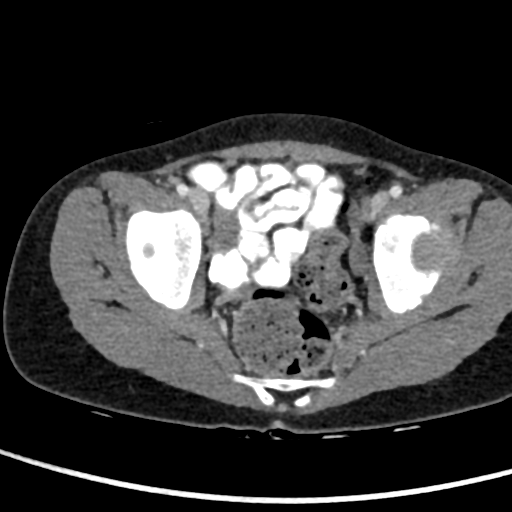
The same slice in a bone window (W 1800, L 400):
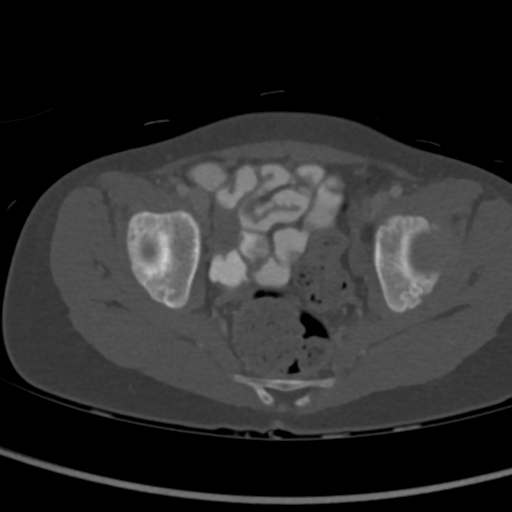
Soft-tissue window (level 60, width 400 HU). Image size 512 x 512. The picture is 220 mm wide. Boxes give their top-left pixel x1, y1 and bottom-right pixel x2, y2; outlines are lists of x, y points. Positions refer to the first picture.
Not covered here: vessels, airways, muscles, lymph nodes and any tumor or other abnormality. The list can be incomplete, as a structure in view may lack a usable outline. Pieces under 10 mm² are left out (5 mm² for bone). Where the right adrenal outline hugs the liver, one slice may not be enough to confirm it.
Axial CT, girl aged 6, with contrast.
Anatomy:
Small intestine: outline [205, 161, 232, 173, 243, 164, 257, 167, 275, 163, 292, 168, 315, 163, 326, 173, 341, 176, 344, 187, 336, 221, 309, 235, 302, 254, 290, 268, 286, 283, 254, 283, 233, 294, 208, 277, 212, 256, 235, 243, 240, 223, 233, 211, 219, 209, 214, 197, 187, 175, 192, 166]
Gonads (ovaries): outline [223, 211, 228, 211, 235, 217, 237, 222, 237, 233, 229, 246, 225, 249, 220, 250, 216, 247, 214, 243, 213, 224, 216, 216]; x1=349 y1=245 x2=367 y2=274
Rectum: outline [266, 286, 287, 288, 329, 326, 331, 354, 315, 372, 299, 377, 263, 375, 246, 366, 236, 352, 233, 329, 238, 310, 252, 289]
Large intestine: outline [325, 228, 335, 228, 347, 237, 348, 245, 339, 256, 339, 261, 354, 282, 354, 294, 352, 300, 347, 303, 327, 311, 317, 311, 307, 304, 303, 293, 295, 285, 292, 268, 306, 252, 312, 234]; outline [368, 172, 374, 174, 374, 179, 368, 189, 367, 217, 363, 224, 360, 226, 349, 226, 346, 223, 344, 216, 339, 212, 340, 206, 346, 196, 351, 196, 354, 198, 358, 197, 358, 190, 360, 184, 364, 175]
Bones: outline [177, 210, 188, 212, 198, 224, 200, 255, 187, 301, 174, 309, 152, 298, 135, 277, 126, 235, 130, 219, 138, 212]; outline [237, 376, 241, 376, 244, 378, 253, 378, 256, 380, 319, 381, 330, 379, 332, 380, 332, 383, 331, 385, 326, 387, 315, 384, 306, 385, 293, 389, 279, 389, 274, 387, 267, 387, 266, 391, 270, 395, 272, 400, 269, 403, 265, 403, 250, 385, 242, 381, 239, 381, 236, 378]; x1=297 y1=396 x2=309 y2=405; outline [395, 215, 421, 216, 433, 226, 429, 231, 422, 232, 414, 238, 411, 245, 411, 262, 417, 270, 425, 273, 436, 272, 438, 276, 431, 290, 421, 298, 420, 302, 402, 312, 393, 311, 387, 305, 374, 265, 376, 232]
Skin surface: outline [264, 112, 312, 113, 342, 118, 404, 144, 510, 180, 510, 400, 406, 429, 321, 437, 189, 427, 103, 413, 49, 393, 19, 373, 1, 345, 1, 287, 24, 224, 44, 193, 68, 173, 96, 159, 172, 138, 227, 118]